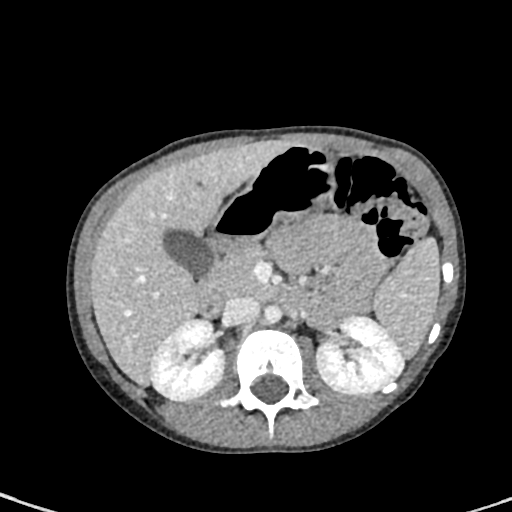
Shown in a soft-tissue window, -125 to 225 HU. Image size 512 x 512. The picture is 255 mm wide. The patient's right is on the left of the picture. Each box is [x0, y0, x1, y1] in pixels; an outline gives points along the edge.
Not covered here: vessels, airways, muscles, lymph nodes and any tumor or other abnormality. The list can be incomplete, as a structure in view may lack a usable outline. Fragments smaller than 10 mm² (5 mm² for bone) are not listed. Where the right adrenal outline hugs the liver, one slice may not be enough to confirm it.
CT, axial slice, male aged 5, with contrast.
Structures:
- Spinal canal: [253, 375, 286, 404]
- Liver: outline 266,141 289,143 264,158 225,197 200,236 178,226 168,226 161,232 161,251 191,280 197,310 179,321 152,350 147,365 148,384 135,381 110,353 94,307 92,264 102,233 123,202 148,177 214,152; 46.0 cm²
- Gallbladder: [162, 228, 214, 278]; 4.3 cm²
- Spleen: outline 429,236 435,240 438,248 437,303 419,348 407,359 377,317 374,300 379,285 396,269 403,257; 12.6 cm²
- Stomach: outline 294,144 316,148 328,157 332,187 323,203 309,214 278,221 254,243 238,248 223,242 209,245 205,240 206,230 223,205 247,186 252,175 269,157; 18.3 cm²
- Pancreas: outline 257,244 260,245 263,250 263,259 254,265 252,270 253,276 259,284 267,284 275,287 277,290 276,296 269,300 260,300 253,296 229,297 228,289 220,282 208,276 211,273 217,275 223,271 230,250 238,250; 5.1 cm²
- Duodenum: [198, 280, 226, 318]; [213, 244, 228, 272]; 2.9 cm²
- Small intestine: outline 313,215 355,217 362,225 373,229 376,251 392,265 375,286 371,311 346,315 331,330 314,327 308,322 301,299 303,287 309,282 325,279 331,272 330,268 316,263 306,271 290,274 272,260 266,246 266,240 282,224; 22.0 cm²
- Large intestine: outline 332,153 364,153 391,162 416,189 428,209 430,221 425,236 400,257 388,259 378,249 378,237 372,225 364,224 356,215 324,213 321,209 334,188; 17.3 cm²
- Right kidney: outline 189,319 208,321 212,327 212,334 206,343 185,353 183,358 188,364 196,366 212,350 219,349 223,352 224,368 221,378 212,388 193,399 176,401 169,399 154,387 150,379 150,364 154,352 162,342 181,323; 10.3 cm²
- Left kidney: outline 349,315 367,317 382,326 394,341 404,361 402,370 389,384 365,395 349,395 334,390 320,377 316,366 317,350 327,341 339,346 347,362 359,360 363,345 340,328 340,320; 11.4 cm²
- Bones: outline 267,330 282,332 293,340 301,358 304,389 317,400 317,403 306,408 281,407 273,418 271,433 268,418 261,409 246,409 239,400 233,405 221,403 234,397 240,390 237,358 242,344 252,333 with a hole 268,360 273,365 273,372 282,376 290,387 289,392 273,405 260,401 249,390 252,380 267,370 265,365; [383, 383, 396, 392]; [429, 324, 439, 342]; [442, 263, 452, 282]
- Skin surface: outline 308,125 354,128 398,140 420,152 438,171 455,203 465,249 465,295 453,335 408,400 369,430 338,445 302,452 215,453 172,441 146,427 116,404 96,382 78,351 66,300 68,253 76,225 90,199 105,182 171,142 217,130